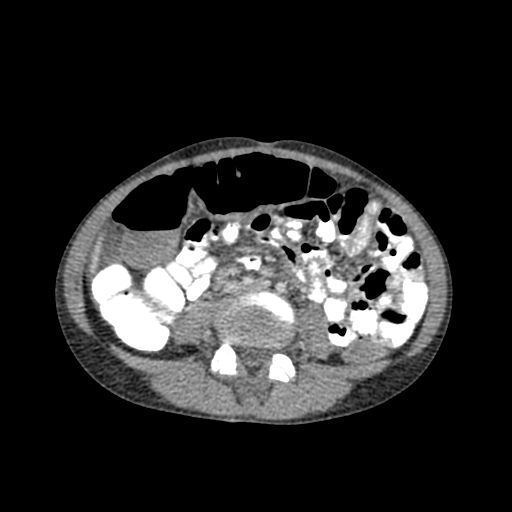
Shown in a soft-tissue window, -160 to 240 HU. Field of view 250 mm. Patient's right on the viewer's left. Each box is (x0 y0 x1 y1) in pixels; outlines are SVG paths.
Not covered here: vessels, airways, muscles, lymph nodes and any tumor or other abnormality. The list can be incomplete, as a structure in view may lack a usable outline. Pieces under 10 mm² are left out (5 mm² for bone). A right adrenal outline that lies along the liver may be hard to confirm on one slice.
Axial CT, 8-year-old girl, with intravenous contrast.
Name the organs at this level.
Liver, small bowel and large bowel.
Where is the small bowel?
Outline M347 184L367 189L393 206L407 222L423 259L427 281L426 306L414 330L399 347L390 338L367 331L354 332L344 345L333 343L328 335L326 312L318 302L282 280L253 273L240 263L221 265L214 272L207 292L194 301L188 299L192 277L178 259V254L186 229L193 221L208 219L245 224L262 214L293 204L328 200Z.
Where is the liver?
At (88 235 103 278).
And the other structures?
Large bowel: outline M252 150L312 162L335 174L340 179L339 184L332 194L324 198L288 203L274 211L260 212L245 222L204 215L188 220L174 256L191 276L183 308L159 351L146 352L128 345L109 328L88 287V282L94 280L100 271L107 240V215L137 183L148 176L182 164Z; outline M357 334H366L383 339L392 344L394 350L387 357L377 361L362 364H349L345 361L343 353L352 339Z
Bone: outline M224 344L230 347L235 354V372L232 374H223L220 373L219 370L214 371L212 369V360L216 352Z; outline M260 292H268L274 294L285 301L292 311L293 320L290 322L281 319L279 315L268 309L263 304L259 305L257 303H252L250 297L257 295Z; outline M276 354H282L286 356L293 366L294 374L292 376H289L286 382L271 378L269 375V369L272 363V358Z
Body surface (skin): outline M222 137L259 143L299 141L339 153L389 184L431 227L449 266L451 311L434 357L422 374L403 391L364 411L324 421L292 425L226 422L132 403L99 384L78 362L62 332L55 299L58 267L75 229L101 199L160 159L191 144Z